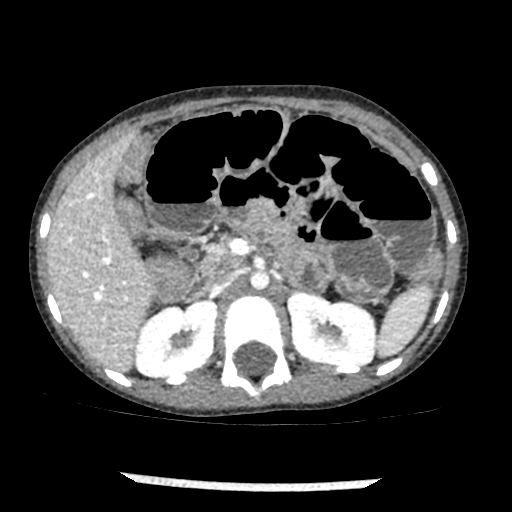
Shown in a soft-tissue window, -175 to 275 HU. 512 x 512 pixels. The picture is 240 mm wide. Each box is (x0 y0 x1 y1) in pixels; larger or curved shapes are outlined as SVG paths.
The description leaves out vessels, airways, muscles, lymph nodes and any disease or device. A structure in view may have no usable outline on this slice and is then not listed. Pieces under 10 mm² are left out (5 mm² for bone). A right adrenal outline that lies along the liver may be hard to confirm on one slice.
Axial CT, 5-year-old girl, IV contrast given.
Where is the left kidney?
Outline M294 293L318 296L331 304L349 302L365 310L373 318L375 326V347L371 361L364 365H331L311 361L301 355L292 342L287 306L288 298Z; area 11.3 cm².
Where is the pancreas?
Outline M223 233L231 236V239L227 245L229 251L232 254L243 256L241 264L237 267L219 268L216 266L212 258L207 254V246L209 244L214 243Z; area 1.7 cm².
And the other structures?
- Liver: outline M137 129L117 164L112 203L117 222L154 283L155 296L133 339L132 366L126 371H119L93 357L68 325L54 294L48 250L56 208L71 180L102 150Z; area 32.9 cm²
- Large bowel: outline M118 194H126L131 197L140 205L143 211L146 229L139 237L135 239L129 237L120 224L116 215L114 200Z; outline M152 131H156L157 133L153 141L152 148L145 159L141 180L137 183L121 185L116 178V174L122 158L140 135Z; outline M156 250H163L178 257L185 262L191 270V276L185 288L179 298L174 301H163L158 297L156 283L145 264L147 257Z; outline M360 125L367 127L375 134L390 142L401 150L413 164L416 170L415 172H413L399 158L370 137L362 129Z; outline M437 247H439L441 250L443 268L438 282L437 292L434 296L432 286L428 282H422L413 286L410 284L408 278L413 272L420 269L428 262L434 250Z; area 11.4 cm²
- Right kidney: outline M201 301H211L216 305L213 347L208 358L193 369L170 376L151 377L140 372L134 360V347L144 324L167 308L177 306L185 310Z; area 10.6 cm²
- Small bowel: outline M244 105L276 108L290 118L315 112L333 116L357 127L401 162L424 186L433 206L437 231L427 261L409 273L396 271L392 285L379 299L358 302L344 297L333 280L321 293L296 287L283 275L270 245L234 230L218 212L202 230L189 233L175 245L166 246L150 222L143 191L146 162L159 134L178 120Z; area 85.5 cm²
- Duodenum: outline M205 258H209L213 265L214 274L211 284L208 290L203 295L188 301H184L182 299V296L201 262Z; area 1.7 cm²
- Vertebral canal: outline M249 343L264 344L273 351L274 361L267 370L261 373L251 374L245 373L236 367L232 359L235 350L241 345Z
- Spleen: outline M422 284L429 285L431 299L420 327L400 350L391 355L380 357L377 353L378 339L389 307L398 296Z; area 5.2 cm²
- Bone: (40 213 50 237); (48 294 61 322); (105 369 131 386); (166 373 186 384); outline M244 296L262 298L275 312L280 325L283 356L291 377L287 382L268 386L257 395H251L240 386H225L221 380L226 356L224 342L226 315L236 301Z with a hole M251 339L267 344L278 357L273 372L264 379L258 391L247 380L237 375L232 361V353L237 347Z; (336 365 359 373); (377 358 401 375); (421 163 437 185); (433 292 448 322); (447 220 456 243)
- Body surface (skin): outline M272 84L328 86L362 96L399 120L441 164L459 200L468 238L465 287L453 322L437 348L409 374L379 391L338 407L194 417L158 411L129 401L78 369L60 349L40 315L32 292L28 261L30 227L40 193L52 171L70 150L105 122L136 104L194 88Z